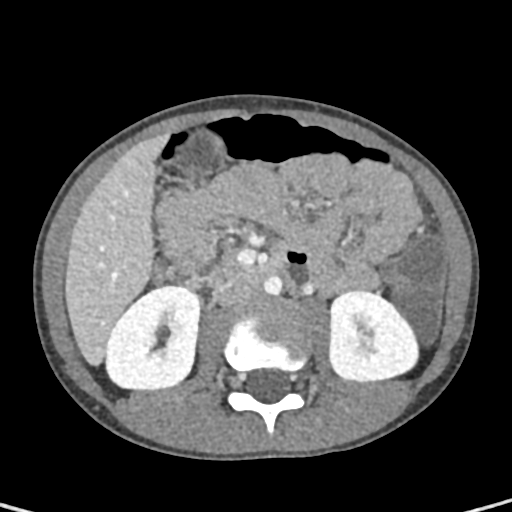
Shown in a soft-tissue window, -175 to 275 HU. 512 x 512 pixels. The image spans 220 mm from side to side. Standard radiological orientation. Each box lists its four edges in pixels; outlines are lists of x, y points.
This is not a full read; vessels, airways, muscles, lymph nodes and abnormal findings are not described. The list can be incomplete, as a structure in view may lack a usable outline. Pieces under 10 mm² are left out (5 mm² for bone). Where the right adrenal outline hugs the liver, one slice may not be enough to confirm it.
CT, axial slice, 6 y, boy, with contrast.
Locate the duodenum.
Outline (213, 271) (227, 271) (230, 273) (230, 275) (220, 286) (216, 302) (210, 308) (205, 309) (202, 307) (199, 297) (184, 283) (184, 281) (193, 277) (206, 275); left=242, top=255, right=280, bottom=280.
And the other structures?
- Liver: outline (168, 132) (153, 158) (155, 174) (150, 198) (153, 252) (149, 275) (111, 327) (102, 359) (92, 364) (78, 344) (67, 306) (66, 272) (73, 229) (88, 197) (117, 161) (137, 144)
- Right kidney: outline (167, 286) (185, 288) (198, 300) (192, 366) (179, 383) (169, 387) (123, 387) (111, 379) (106, 368) (110, 334) (136, 301)
- Large intestine: left=152, top=259, right=167, bottom=283; outline (180, 129) (189, 130) (191, 134) (180, 147) (173, 161) (170, 163) (165, 163) (160, 159) (160, 150) (171, 134); outline (256, 112) (282, 112) (303, 122) (325, 126) (389, 151) (392, 161) (387, 165) (363, 160) (350, 165) (338, 155) (307, 154) (281, 165) (269, 165) (220, 157) (220, 139) (201, 124) (222, 116); outline (424, 234) (433, 234) (442, 239) (447, 251) (439, 331) (436, 338) (426, 345) (420, 343) (416, 333) (392, 300) (390, 287) (379, 275) (379, 267) (384, 260) (398, 255)
- Small intestine: outline (307, 156) (332, 156) (351, 167) (364, 162) (386, 166) (399, 171) (411, 182) (422, 220) (401, 246) (376, 264) (381, 282) (379, 289) (352, 289) (325, 298) (309, 283) (299, 290) (288, 288) (284, 282) (282, 259) (272, 250) (278, 238) (276, 233) (270, 227) (233, 215) (213, 217) (206, 223) (205, 228) (216, 244) (216, 255) (197, 272) (180, 272) (164, 255) (156, 211) (165, 193) (197, 190) (235, 165) (276, 170)
- Gallbladder: left=177, top=132, right=219, bottom=175
- Spinal canal: left=245, top=369, right=290, bottom=401
- Left kidney: outline (349, 292) (378, 295) (403, 318) (417, 344) (417, 358) (410, 368) (392, 377) (369, 381) (348, 379) (334, 370) (329, 353) (330, 309) (336, 298)
- Bones: outline (250, 319) (255, 321) (252, 330) (261, 341) (277, 344) (285, 348) (291, 360) (303, 360) (303, 364) (295, 370) (279, 367) (256, 367) (240, 371) (234, 368) (227, 360) (224, 351) (234, 327) (238, 323); outline (234, 392) (248, 394) (256, 401) (263, 404) (274, 404) (280, 401) (288, 394) (297, 394) (302, 399) (303, 404) (298, 408) (281, 410) (276, 415) (273, 424) (273, 430) (270, 432) (268, 431) (264, 418) (260, 413) (254, 410) (237, 410) (231, 405) (228, 398)
- Skin surface: outline (232, 95) (308, 100) (346, 110) (377, 124) (412, 146) (439, 170) (469, 219) (477, 247) (479, 283) (475, 322) (463, 360) (446, 387) (426, 408) (391, 432) (364, 445) (315, 456) (247, 460) (206, 460) (155, 451) (120, 437) (86, 413) (60, 383) (44, 353) (34, 313) (34, 253) (44, 219) (65, 180) (88, 154) (131, 124) (172, 106)